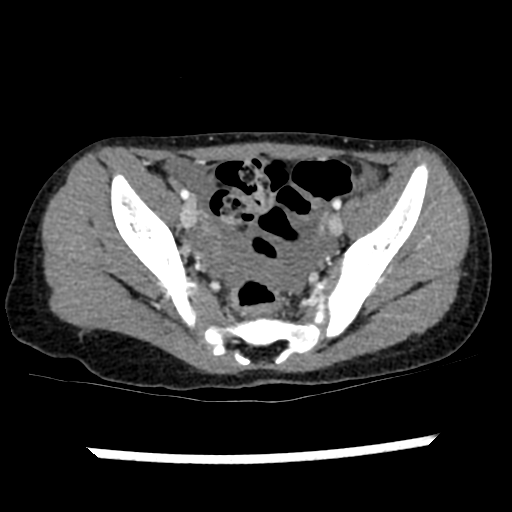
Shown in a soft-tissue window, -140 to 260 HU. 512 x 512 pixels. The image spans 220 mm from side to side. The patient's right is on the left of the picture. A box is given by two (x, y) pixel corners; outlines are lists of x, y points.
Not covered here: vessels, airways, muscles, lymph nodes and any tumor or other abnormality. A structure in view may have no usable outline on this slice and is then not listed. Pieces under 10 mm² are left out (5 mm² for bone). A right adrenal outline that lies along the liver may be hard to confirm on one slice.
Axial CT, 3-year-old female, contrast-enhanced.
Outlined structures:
- Large intestine: outline (250, 157) (283, 158) (289, 162) (339, 158) (351, 166) (354, 188) (331, 202) (322, 203) (312, 218) (293, 217) (291, 219) (300, 232) (298, 241) (284, 243) (274, 239) (279, 256) (275, 260) (266, 259) (249, 247) (250, 237) (261, 233) (256, 227) (220, 221) (212, 215) (208, 204) (214, 186) (215, 165) (225, 159); (232, 277)-(281, 314)
- Bones: outline (117, 175) (126, 180) (173, 237) (184, 269) (187, 301) (195, 315) (192, 325) (181, 316) (163, 283) (120, 235) (111, 205) (112, 182); (205, 327)-(224, 355); outline (259, 319) (276, 320) (301, 326) (312, 324) (319, 330) (319, 335) (317, 341) (308, 350) (303, 352) (293, 351) (283, 361) (277, 363) (276, 360) (280, 355) (290, 347) (290, 342) (287, 339) (279, 338) (268, 343) (255, 344) (226, 329) (234, 328) (238, 325); (315, 298)-(323, 323); outline (421, 165) (427, 170) (427, 180) (420, 212) (412, 230) (352, 320) (338, 334) (326, 335) (330, 320) (328, 298) (340, 278) (344, 254) (353, 243) (386, 219) (414, 170)
- Skin surface: outline (218, 132) (309, 132) (371, 139) (413, 139) (431, 144) (443, 152) (473, 191) (486, 223) (491, 247) (489, 296) (479, 322) (466, 341) (438, 361) (396, 375) (330, 385) (194, 391) (115, 383) (76, 363) (52, 357) (24, 343) (10, 324) (4, 297) (24, 220) (48, 178) (75, 153) (107, 138)